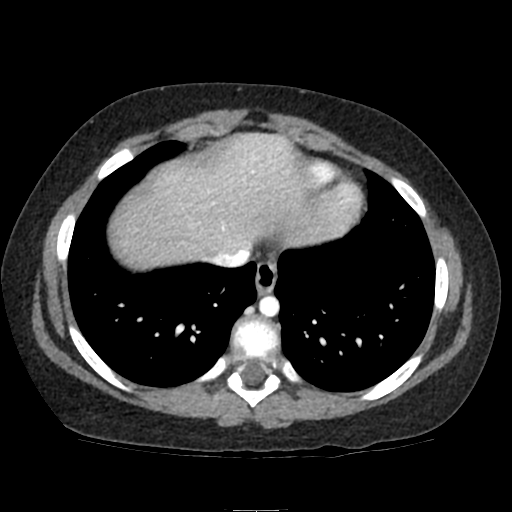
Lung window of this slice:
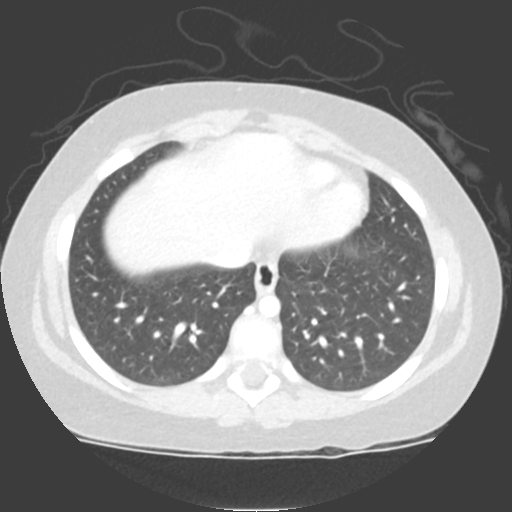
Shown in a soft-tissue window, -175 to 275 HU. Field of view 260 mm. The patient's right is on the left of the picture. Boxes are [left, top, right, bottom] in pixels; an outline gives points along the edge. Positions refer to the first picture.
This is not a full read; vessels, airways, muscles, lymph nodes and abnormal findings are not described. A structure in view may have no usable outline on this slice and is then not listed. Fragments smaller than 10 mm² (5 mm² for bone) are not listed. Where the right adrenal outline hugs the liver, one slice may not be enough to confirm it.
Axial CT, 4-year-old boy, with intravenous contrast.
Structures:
[{"structure": "vertebral canal", "location": ["outline 251,361 258,362 262,366 264,371 263,378 256,383 247,382 242,375 242,370 244,366"]},
{"structure": "right lung", "location": ["outline 171,141 182,147 149,167 117,198 105,218 103,240 107,254 120,270 130,276 194,264 241,268 252,263 255,266 255,299 237,316 223,352 206,371 176,385 147,385 113,369 82,332 70,298 68,259 76,223 98,185 149,148 with a hole 181,321 186,324 186,329 174,339 173,329 with a hole 190,323 195,323 202,331 196,336 195,345 188,339"]},
{"structure": "left lung", "location": ["outline 368,172 384,180 421,222 433,259 433,302 421,340 394,371 360,389 333,391 305,379 282,348 280,300 274,292 279,277 278,262 287,253 308,253 338,246 348,240 368,211"]},
{"structure": "heart", "location": ["outline 306,156 326,160 342,168 360,188 365,206 357,223 348,231 324,241 297,246 286,239 284,231 304,202 296,175 296,165"]},
{"structure": "esophagus", "location": ["outline 263,262 268,262 272,264 276,270 276,277 273,290 269,293 261,293 256,288 255,279 257,267 260,263"]},
{"structure": "liver", "location": ["outline 247,133 281,136 300,154 293,171 302,203 290,216 282,233 259,237 245,249 145,269 130,267 118,259 110,244 109,226 117,206 129,193 163,165 174,161 204,161 235,137"]},
{"structure": "bone", "location": ["outline 69,215 72,215 74,218 73,231 69,242 67,254 64,259 60,259 57,254 57,236 63,221", "outline 71,327 80,334 97,356 110,370 113,376 127,389 119,387 108,381 87,362 76,347 72,339 70,333", "outline 124,149 127,149 130,152 132,155 131,159 105,176 101,178 98,177 101,167 112,156", "[201, 358, 225, 380]", "outline 234,372 238,373 242,381 241,387 248,391 262,390 265,386 264,384 266,380 271,374 277,377 279,382 274,390 258,401 254,406 252,406 229,386 227,380", "outline 251,321 258,321 260,323 264,323 275,334 276,344 266,352 264,357 247,356 245,350 240,345 237,345 235,343 235,334 238,330 238,327 246,322 248,323", "[283, 362, 297, 380]", "outline 418,356 420,359 414,370 395,389 375,399 363,398 367,393 394,373 405,363", "outline 393,179 402,181 417,194 425,209 424,215 421,215 401,195 395,187", "outline 440,258 445,262 448,271 448,288 444,304 439,308 436,306 435,303 435,286 436,268 438,260"]},
{"structure": "body surface (skin)", "location": ["outline 199,82 291,86 369,106 391,116 418,136 458,183 481,219 493,246 500,276 500,307 493,342 481,373 462,404 443,423 416,437 361,449 201,452 87,437 67,426 49,405 24,362 1,300 1,251 40,177 63,145 88,119 129,94 159,86"]}]